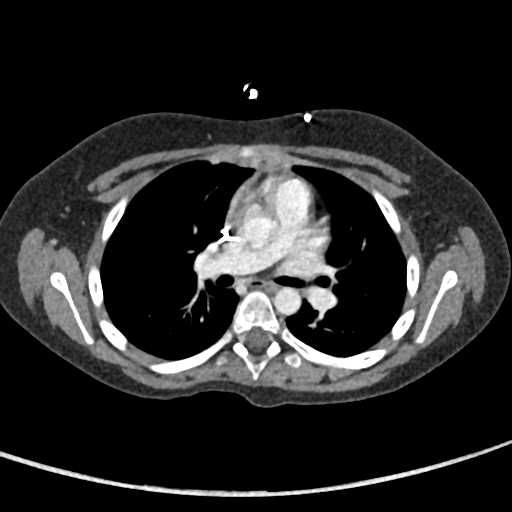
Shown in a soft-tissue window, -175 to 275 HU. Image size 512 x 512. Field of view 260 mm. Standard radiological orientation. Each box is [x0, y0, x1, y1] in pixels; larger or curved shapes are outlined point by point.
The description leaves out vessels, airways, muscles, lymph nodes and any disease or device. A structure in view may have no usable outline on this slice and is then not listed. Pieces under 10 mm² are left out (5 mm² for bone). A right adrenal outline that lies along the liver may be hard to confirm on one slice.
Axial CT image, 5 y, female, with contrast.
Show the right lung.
Outline 195,161 212,165 232,164 247,168 250,174 232,194 217,235 195,256 192,270 196,293 187,307 206,289 207,282 214,283 223,275 231,277 229,287 238,300 231,321 214,342 186,357 170,359 139,348 114,324 104,302 100,268 108,241 137,193 167,170.
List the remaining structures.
Esophagus: [244, 279, 274, 291]
Spinal canal: [247, 328, 268, 351]
Left lung: outline 304,166 339,174 368,193 395,236 405,260 405,295 398,317 379,340 353,355 338,356 320,351 299,339 286,323 287,318 305,303 316,312 316,322 338,303 332,288 338,268 326,260 332,240 331,215 316,188 298,172; [317, 277, 330, 287]
Skeleton: outline 54,272 61,273 65,278 73,305 77,311 85,330 92,340 91,343 88,343 85,340 84,335 74,315 74,312 64,294 52,285 50,277; [88, 268, 102, 305]; outline 102,320 105,320 110,323 125,338 124,349 120,349 115,346 106,337 100,325 100,322; outline 123,199 125,200 123,212 110,234 104,240 102,239 102,233 105,221 113,208; outline 227,334 230,335 229,339 203,362 197,365 174,373 162,373 154,370 151,367 153,365 175,362 195,356 215,345 225,338; outline 273,342 277,343 279,351 271,357 271,359 262,368 262,370 255,379 245,360 234,350 233,347 235,344 240,343 250,354 255,356 261,356 267,351; [234, 292, 278, 333]; outline 284,330 286,330 293,337 318,352 334,358 348,358 364,352 379,349 385,350 385,352 377,361 371,365 357,369 337,367 324,363 318,363 307,359 292,345 289,344 282,336; [286, 355, 300, 367]; outline 375,192 386,199 394,210 399,223 398,231 394,230 388,222 374,195; [392, 310, 414, 339]; [407, 256, 419, 295]; outline 449,270 455,272 457,280 451,287 443,293 427,327 423,340 421,342 418,342 416,340 424,327 429,311 438,294 443,277
Outer skin contour: outline 317,109 367,112 385,118 412,134 472,183 510,242 510,292 484,329 429,373 395,391 344,403 261,406 224,392 151,399 120,391 94,379 55,354 1,310 1,209 32,176 84,138 118,120 153,112 255,119